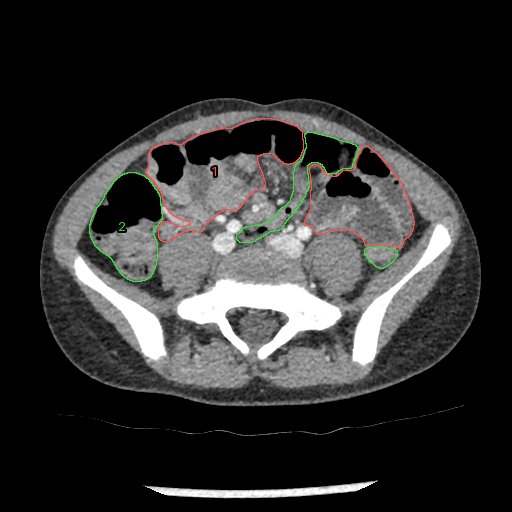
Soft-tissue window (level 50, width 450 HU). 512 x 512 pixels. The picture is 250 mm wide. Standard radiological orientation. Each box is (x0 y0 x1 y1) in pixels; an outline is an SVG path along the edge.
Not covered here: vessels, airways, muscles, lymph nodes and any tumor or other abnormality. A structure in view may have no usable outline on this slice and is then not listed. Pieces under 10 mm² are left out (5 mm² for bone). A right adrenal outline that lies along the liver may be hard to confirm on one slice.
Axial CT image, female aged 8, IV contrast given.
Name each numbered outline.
1: small intestine
2: large intestine
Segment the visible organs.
Small intestine: outline M256 118L278 119L297 126L303 139L300 157L286 164L271 153L259 155L257 160L265 189H256L236 211L227 209L217 213L200 232L188 230L167 241L160 240L158 227L163 221L179 226L190 222L169 212L159 189L146 174L150 149L167 142L181 144L197 134L231 128Z; outline M361 146L371 148L389 165L409 202L414 224L400 248L383 244L365 245L360 236L346 229L317 234L310 225L303 224L310 209V165L317 164L325 174L333 176L342 170H352Z. The large intestine is at outline M127 172L144 175L160 196L162 219L153 230L157 242L156 265L151 276L141 281L124 277L112 260L94 245L89 233L91 217L107 189L117 177Z; outline M306 132H314L355 144L358 150L352 167L343 168L336 173H326L321 164L310 163L307 166L309 187L301 203L282 228L270 231L252 242H239L236 239V234L243 227L261 224L269 220L290 200L293 190V170L295 164L303 156L306 147L304 137Z; outline M367 247L394 248L397 250V255L395 259L387 266L379 268L370 262L366 257L364 249Z. Bones at outline M78 256L107 286L139 304L155 316L161 327L165 355L155 360L144 354L132 327L121 311L98 291L78 278L73 266Z; outline M227 278L245 284H296L338 308L341 315L323 329L296 332L261 359L258 350L270 342L289 319L283 312L270 308L237 306L225 313L232 331L248 347L247 353H243L215 322L198 323L183 318L177 311L183 300L203 294L217 281Z; outline M438 224L447 229L450 243L427 265L406 281L391 298L381 321L376 352L373 359L364 365L354 361L352 359L354 336L363 313L377 297L395 285L415 266L428 246L434 229Z. The skin surface is at outline M217 98L260 104L312 99L335 105L405 148L449 184L473 230L481 278L473 318L445 356L412 377L358 397L319 404L258 407L211 405L170 395L121 389L92 378L66 357L48 326L40 291L42 245L56 205L90 166L136 132L179 108Z.